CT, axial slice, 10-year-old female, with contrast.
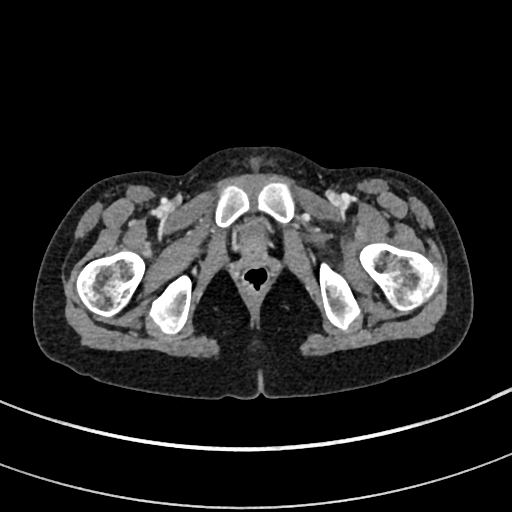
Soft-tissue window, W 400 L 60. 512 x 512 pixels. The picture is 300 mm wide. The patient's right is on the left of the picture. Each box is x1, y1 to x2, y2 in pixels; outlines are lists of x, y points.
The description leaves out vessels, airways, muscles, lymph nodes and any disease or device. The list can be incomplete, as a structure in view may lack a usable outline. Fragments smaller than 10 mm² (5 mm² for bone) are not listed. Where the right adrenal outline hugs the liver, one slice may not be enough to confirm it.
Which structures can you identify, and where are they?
- Right proximal femur: outline [120, 252, 131, 252, 137, 255, 144, 265, 143, 274, 130, 298, 119, 310, 111, 315, 96, 313, 82, 300, 77, 287, 78, 278, 90, 262, 111, 257]; 10.5 cm²
- Urinary bladder: x1=238 y1=221 x2=266 y2=252; 2.7 cm²
- Rectum: x1=240 y1=265 x2=270 y2=299; 2.6 cm²
- Left proximal femur: outline [377, 243, 420, 254, 434, 266, 437, 280, 431, 293, 422, 303, 408, 310, 397, 308, 365, 269, 360, 260, 360, 253, 364, 247]; 11.8 cm²
- Other bones: x1=150 y1=276 x2=191 y2=333; x1=216 y1=186 x2=248 y2=226; x1=258 y1=184 x2=293 y2=222; x1=320 y1=264 x2=359 y2=329
- Skin surface: outline [240, 146, 284, 148, 334, 169, 348, 166, 388, 168, 408, 174, 427, 186, 451, 215, 471, 274, 473, 315, 457, 348, 436, 365, 415, 375, 361, 391, 313, 399, 167, 399, 115, 389, 53, 361, 36, 339, 32, 302, 46, 249, 72, 205, 91, 186, 105, 178, 129, 172, 177, 174, 211, 154]